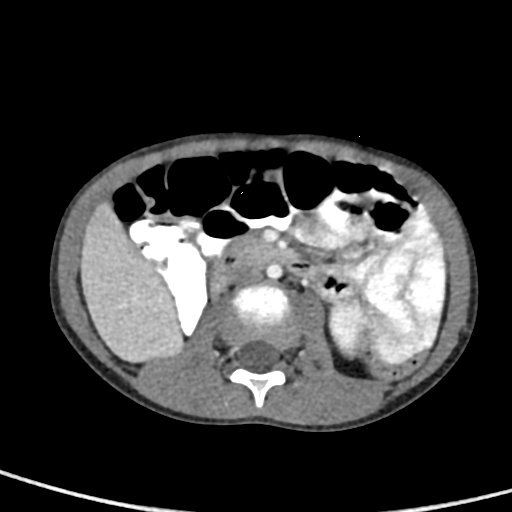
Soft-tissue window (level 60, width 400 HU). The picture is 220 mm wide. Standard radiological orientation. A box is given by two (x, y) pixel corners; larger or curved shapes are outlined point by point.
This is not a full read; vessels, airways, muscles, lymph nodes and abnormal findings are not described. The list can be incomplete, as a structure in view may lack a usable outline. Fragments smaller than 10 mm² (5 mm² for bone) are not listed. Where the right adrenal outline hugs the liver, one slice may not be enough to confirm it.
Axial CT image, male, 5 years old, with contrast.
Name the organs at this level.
Liver, pancreas, duodenum, small intestine, large intestine and left kidney.
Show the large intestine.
Outline (264, 148) (283, 149) (285, 156) (282, 162) (276, 167) (254, 168) (247, 182) (234, 186) (219, 204) (203, 215) (199, 230) (191, 238) (206, 263) (207, 303) (193, 333) (187, 337) (182, 332) (165, 280) (123, 228) (110, 206) (110, 197) (130, 178) (167, 160) (215, 151); outline (424, 352) (428, 352) (427, 358) (418, 368) (410, 374) (394, 381) (380, 379) (371, 373) (369, 370) (371, 364) (376, 361) (391, 366) (400, 366) (413, 357).
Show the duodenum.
Outline (248, 236) (257, 236) (262, 241) (252, 243) (244, 249) (243, 262) (229, 279) (224, 294) (213, 302) (210, 295) (209, 285) (210, 267) (222, 256) (227, 247) (234, 242); (275, 249)-(313, 278).
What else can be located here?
- Liver: outline (101, 204) (108, 206) (127, 238) (160, 277) (169, 293) (182, 341) (180, 352) (174, 356) (152, 357) (136, 363) (126, 361) (110, 349) (96, 330) (86, 305) (80, 264) (86, 225)
- Pancreas: (246, 244)-(275, 267)
- Small intestine: outline (295, 148) (378, 164) (399, 177) (424, 203) (438, 228) (445, 264) (443, 308) (430, 348) (398, 364) (374, 357) (361, 359) (367, 325) (362, 303) (356, 298) (326, 302) (316, 292) (314, 276) (319, 266) (333, 261) (363, 260) (376, 249) (377, 243) (373, 240) (341, 251) (325, 251) (309, 247) (271, 227) (264, 227) (230, 242) (210, 263) (198, 248) (194, 238) (202, 229) (204, 216) (222, 204) (234, 188) (245, 185) (254, 170) (279, 168)
- Left kidney: (329, 300)-(365, 358)
- Bones: outline (237, 369) (243, 369) (255, 374) (265, 374) (272, 371) (280, 371) (283, 373) (285, 379) (282, 384) (273, 385) (266, 391) (263, 397) (263, 402) (259, 407) (256, 405) (254, 393) (246, 385) (231, 380) (230, 376); (234, 286)-(287, 322)
- Skin surface: outline (215, 132) (318, 134) (343, 138) (411, 160) (443, 186) (459, 209) (473, 245) (478, 303) (465, 348) (435, 385) (394, 413) (345, 430) (314, 432) (257, 424) (208, 425) (168, 417) (140, 405) (112, 387) (82, 359) (62, 332) (50, 298) (52, 247) (68, 204) (93, 176) (135, 150) (174, 138)